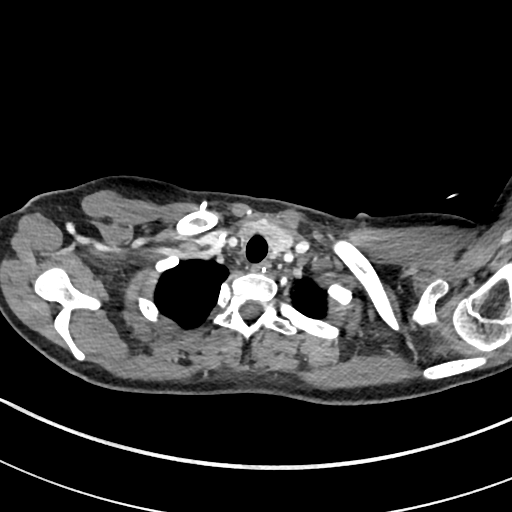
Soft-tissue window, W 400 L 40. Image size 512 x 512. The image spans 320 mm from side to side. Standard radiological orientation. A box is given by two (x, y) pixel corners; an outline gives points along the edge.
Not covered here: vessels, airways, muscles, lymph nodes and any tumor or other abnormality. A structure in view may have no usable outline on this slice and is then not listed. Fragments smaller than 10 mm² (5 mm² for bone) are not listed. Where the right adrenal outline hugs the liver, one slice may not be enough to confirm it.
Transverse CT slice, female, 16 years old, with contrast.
Structures:
- Spinal canal: outline (247, 300) (256, 300) (262, 305) (263, 310) (260, 316) (255, 319) (247, 319) (241, 314) (239, 309) (240, 306)
- Right lung: outline (188, 260) (214, 262) (227, 269) (227, 276) (219, 286) (215, 304) (205, 318) (193, 327) (184, 327) (164, 314) (158, 308) (155, 299) (156, 288) (162, 275) (181, 262)
- Left lung: outline (300, 280) (307, 280) (313, 283) (324, 292) (325, 311) (322, 316) (311, 317) (304, 314) (295, 307) (292, 296) (296, 290) (296, 283)
- Esophagus: (249, 261)-(272, 275)
- Bones: outline (52, 268) (63, 270) (74, 288) (99, 302) (99, 306) (96, 309) (78, 307) (70, 310) (68, 331) (73, 343) (84, 355) (83, 359) (78, 359) (74, 355) (65, 340) (54, 327) (55, 319) (64, 307) (58, 301) (43, 298) (35, 290) (36, 280) (43, 273); outline (140, 298) (149, 300) (155, 306) (157, 314) (154, 321) (148, 319) (142, 313) (139, 306); (156, 255)-(178, 271); outline (196, 211) (206, 211) (212, 213) (217, 217) (216, 223) (209, 229) (195, 234) (183, 235) (179, 233) (177, 230) (178, 222) (183, 217); outline (248, 274) (261, 274) (272, 280) (276, 286) (275, 293) (267, 301) (246, 299) (238, 306) (238, 313) (248, 327) (258, 320) (269, 305) (274, 309) (278, 318) (286, 320) (291, 326) (293, 324) (291, 321) (281, 311) (282, 305) (286, 304) (307, 318) (333, 326) (337, 329) (337, 335) (334, 338) (320, 337) (299, 327) (295, 329) (294, 333) (284, 333) (262, 323) (246, 337) (236, 329) (216, 323) (215, 318) (227, 309) (234, 295) (233, 282); (218, 283)-(230, 306); outline (333, 284) (337, 284) (351, 293) (351, 299) (346, 304) (342, 304) (332, 297) (328, 292) (330, 286); outline (341, 241) (351, 244) (373, 268) (389, 302) (391, 311) (398, 326) (397, 329) (390, 326) (380, 315) (363, 284) (335, 251) (335, 245); outline (437, 280) (445, 282) (447, 284) (447, 290) (440, 295) (435, 301) (435, 321) (421, 324) (414, 319) (414, 313) (418, 307) (422, 295) (428, 286); outline (471, 358) (483, 358) (485, 361) (482, 364) (466, 371) (443, 377) (432, 378) (424, 374) (424, 371) (428, 368) (447, 362); outline (506, 264) (510, 264) (511, 269) (510, 335) (500, 346) (489, 351) (481, 350) (463, 338) (456, 330) (452, 317) (464, 299) (477, 291)
- Skin surface: outline (106, 176) (142, 176) (197, 191) (271, 198) (337, 216) (441, 212) (470, 220) (484, 216) (510, 182) (510, 369) (429, 395) (369, 405) (324, 405) (257, 392) (217, 395) (133, 393) (85, 381) (43, 355) (1, 317) (0, 219) (1, 215) (16, 210) (40, 194)